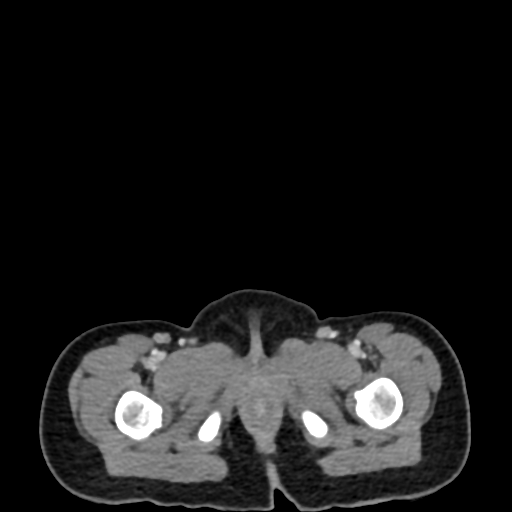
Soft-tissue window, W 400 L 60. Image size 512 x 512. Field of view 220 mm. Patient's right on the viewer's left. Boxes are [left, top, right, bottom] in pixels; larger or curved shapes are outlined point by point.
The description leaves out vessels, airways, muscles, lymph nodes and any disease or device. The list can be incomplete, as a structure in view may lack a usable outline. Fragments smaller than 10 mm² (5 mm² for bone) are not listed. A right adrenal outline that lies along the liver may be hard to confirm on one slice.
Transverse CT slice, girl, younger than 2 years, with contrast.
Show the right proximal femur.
Outline 132,390 140,392 161,408 161,426 156,427 149,435 140,439 130,437 123,433 118,428 114,417 115,407 119,399 125,392.
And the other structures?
Rectum: outline 256,396 267,397 271,399 275,405 274,422 272,427 268,431 259,431 253,429 249,425 246,417 245,406 251,398
Left proximal femur: outline 378,378 389,378 396,385 403,401 403,408 399,417 392,424 384,428 375,428 369,425 356,412 357,400 354,395 355,392
Other bones: [198, 412, 220, 441]; [302, 411, 327, 437]
Skin surface: outline 240,290 267,290 282,294 309,307 321,318 391,310 412,314 436,328 457,357 469,400 469,451 455,477 431,495 362,507 333,507 324,511 298,510 279,491 274,495 272,510 220,511 209,507 166,507 144,500 117,505 92,503 65,489 46,463 38,431 46,382 62,351 87,330 112,322 162,320 189,326 211,302